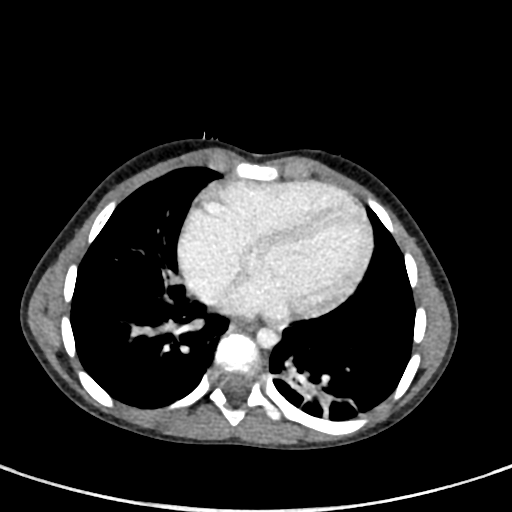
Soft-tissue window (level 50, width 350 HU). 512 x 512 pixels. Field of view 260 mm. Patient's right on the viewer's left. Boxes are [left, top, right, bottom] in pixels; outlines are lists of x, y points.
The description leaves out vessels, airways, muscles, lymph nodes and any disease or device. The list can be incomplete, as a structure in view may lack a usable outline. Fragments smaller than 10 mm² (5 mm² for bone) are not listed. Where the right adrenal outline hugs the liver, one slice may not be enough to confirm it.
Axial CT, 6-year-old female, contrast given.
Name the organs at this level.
Spinal canal, right lung, left lung, heart and esophagus.
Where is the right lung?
Outline 184,168 206,168 218,175 199,186 189,199 175,242 175,268 168,266 159,250 155,253 162,264 159,273 163,285 155,299 169,308 184,307 169,293 171,288 180,286 187,303 201,305 204,315 188,319 184,313 180,319 168,317 156,325 138,323 135,317 118,319 120,324 127,326 122,347 126,349 140,337 160,336 162,343 157,353 160,359 174,347 187,356 194,350 181,338 202,330 207,316 216,322 224,319 227,326 222,333 205,340 206,350 212,341 215,342 211,360 188,393 158,407 139,407 111,395 82,364 72,330 72,299 78,269 114,211 139,188 with a hole 158,226 166,233 164,249 161,236 155,234 with a hole 130,247 142,247 146,258 132,252.
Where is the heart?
Outline 222,181 316,181 350,193 363,209 371,234 367,263 353,290 333,308 293,320 227,314 197,299 180,272 178,243 197,198 210,185.
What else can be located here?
Spinal canal: [223, 374, 250, 401]
Left lung: outline 371,213 389,233 403,257 415,313 409,358 397,384 379,402 362,409 350,395 338,395 332,391 332,376 328,372 322,371 314,379 308,369 298,368 293,353 281,361 278,371 273,372 270,357 282,343 287,328 307,324 329,314 364,284 378,255; [304, 404, 320, 415]; [330, 403, 354, 419]
Esophagus: [235, 318, 257, 331]
Bones: [62, 319, 73, 354]; [64, 267, 75, 299]; outline 82,373 90,377 107,394 111,401 109,405 104,405 90,395 80,380 80,375; [89, 204, 113, 239]; [176, 378, 207, 405]; outline 217,389 222,393 225,399 223,404 223,407 225,409 229,411 242,413 243,415 237,423 232,424 224,414 222,409 212,399 211,394; [216, 334, 255, 370]; [238, 164, 276, 179]; outline 256,385 259,387 261,394 277,411 277,417 272,417 267,409 261,404 250,405 248,403 248,399 252,389; outline 269,379 271,380 276,390 289,403 306,414 333,422 360,420 363,423 361,426 351,432 342,434 331,434 319,431 290,419 267,394 266,384; [370, 202, 391, 229]; outline 414,356 417,356 419,358 419,363 415,373 405,391 401,395 397,396 396,391 398,385 408,363; [406, 256, 417, 284]; [414, 309, 425, 341]
Skin surface: outline 195,138 220,140 255,152 299,148 330,152 366,169 405,207 437,257 453,292 457,310 457,336 451,357 431,390 407,415 374,435 328,448 290,450 179,443 141,435 88,413 69,399 49,377 28,345 20,320 24,290 37,263 82,203 115,169 155,146